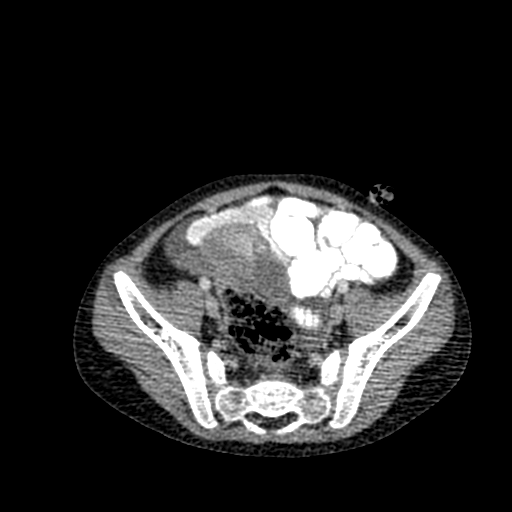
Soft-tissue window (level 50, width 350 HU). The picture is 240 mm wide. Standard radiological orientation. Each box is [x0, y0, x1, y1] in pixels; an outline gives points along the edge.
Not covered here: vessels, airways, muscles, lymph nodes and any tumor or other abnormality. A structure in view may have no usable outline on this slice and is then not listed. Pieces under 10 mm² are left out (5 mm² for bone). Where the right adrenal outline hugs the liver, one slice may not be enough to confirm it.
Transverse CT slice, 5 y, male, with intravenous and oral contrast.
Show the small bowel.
Outline 263,194 305,198 366,218 397,246 400,264 395,277 378,287 362,285 346,277 337,280 331,288 323,323 309,330 298,325 282,304 251,285 188,275 166,262 164,238 177,221 196,212; area 42.0 cm².
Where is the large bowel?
Outline 230,283 248,288 277,303 287,312 300,348 295,362 289,368 277,372 262,369 250,361 228,338 220,312 219,292 224,284; area 10.8 cm².
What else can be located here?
Bone: outline 119,271 128,276 145,300 166,321 199,343 197,347 207,397 216,423 213,427 206,427 198,421 171,361 131,318 115,284 114,275; [207, 351, 225, 384]; outline 265,381 284,382 302,392 322,389 330,405 326,417 318,423 306,421 291,431 279,433 279,430 299,419 300,415 296,411 290,410 276,416 249,411 245,414 245,419 264,431 258,433 249,429 242,421 230,420 216,407 217,394 227,386 236,385 245,390; outline 336,350 340,358 336,379 326,385 322,382 322,363; outline 428,273 437,274 440,280 425,311 416,324 394,342 376,362 349,421 341,427 333,427 330,423 336,413 337,393 342,385 343,368 349,354 349,345 384,324 407,301
Body surface (skin): outline 270,173 322,175 350,185 356,194 374,199 441,254 464,294 471,321 471,348 461,377 431,408 394,433 363,447 295,458 249,457 193,447 161,435 108,405 87,386 76,367 73,330 77,309 90,278 110,250 158,211 199,186 227,176